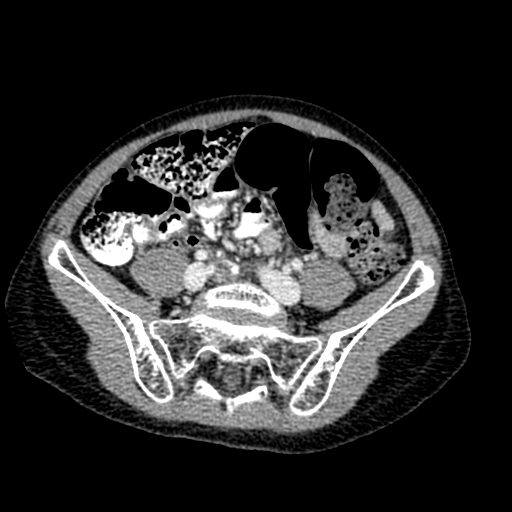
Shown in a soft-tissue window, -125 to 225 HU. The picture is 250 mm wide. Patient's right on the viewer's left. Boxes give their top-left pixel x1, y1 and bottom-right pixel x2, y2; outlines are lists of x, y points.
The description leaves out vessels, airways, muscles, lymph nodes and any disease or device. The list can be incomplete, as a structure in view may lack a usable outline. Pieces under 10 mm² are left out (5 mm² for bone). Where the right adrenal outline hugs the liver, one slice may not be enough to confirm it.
Transverse CT slice, female aged 7, IV and oral contrast given.
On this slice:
[{"structure": "small intestine", "location": ["outline [247, 188, 264, 192, 269, 197, 299, 254, 298, 264, 255, 269, 213, 281, 187, 293, 187, 260, 180, 252, 168, 247, 171, 232, 177, 224, 189, 219, 198, 204, 207, 198]"], "area": "20.5 cm²"},
{"structure": "large intestine", "location": ["outline [236, 120, 290, 124, 342, 140, 362, 153, 380, 173, 405, 221, 410, 242, 410, 253, 405, 262, 380, 283, 367, 287, 334, 254, 320, 247, 298, 245, 271, 189, 250, 184, 199, 199, 192, 204, 187, 215, 174, 218, 122, 263, 105, 263, 85, 248, 82, 240, 84, 213, 104, 183, 124, 162, 166, 134]"], "area": "70.6 cm²"},
{"structure": "bones", "location": ["outline [59, 241, 66, 244, 78, 268, 97, 290, 114, 304, 135, 314, 141, 320, 151, 346, 168, 376, 171, 386, 169, 399, 156, 400, 139, 383, 134, 374, 124, 334, 110, 312, 84, 286, 49, 262, 54, 247]", "outline [198, 315, 240, 326, 274, 328, 295, 338, 315, 338, 320, 349, 284, 388, 276, 383, 271, 366, 263, 358, 225, 360, 209, 349, 201, 350, 183, 373, 175, 377, 171, 374, 166, 350, 151, 335, 150, 325, 157, 320, 186, 320]", "x1=196 y1=381 x2=218 y2=397", "x1=206 y1=284 x2=278 y2=315", "x1=232 y1=386 x2=266 y2=403", "outline [417, 261, 431, 270, 432, 285, 379, 317, 347, 353, 326, 399, 312, 413, 307, 415, 295, 413, 291, 407, 294, 395, 318, 362, 331, 335, 351, 328, 373, 315, 385, 300, 398, 291, 409, 269]"]},
{"structure": "skin surface", "location": ["outline [232, 94, 267, 94, 304, 100, 326, 108, 359, 127, 385, 148, 421, 189, 441, 223, 453, 256, 470, 326, 470, 348, 463, 365, 439, 391, 404, 417, 332, 449, 307, 454, 243, 450, 156, 435, 112, 421, 83, 407, 29, 370, 18, 349, 6, 311, 5, 293, 18, 258, 54, 199, 82, 168, 119, 137, 152, 118, 194, 102]"]}]